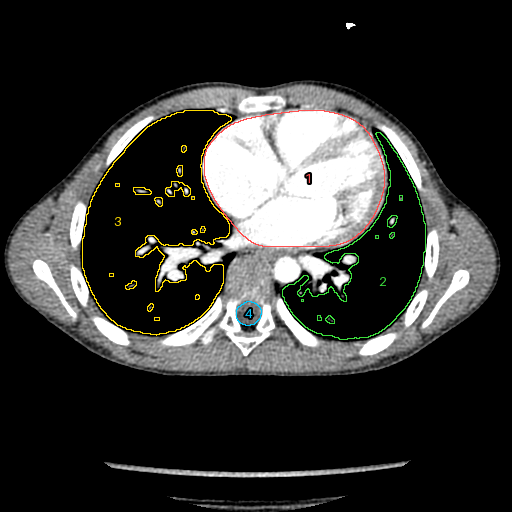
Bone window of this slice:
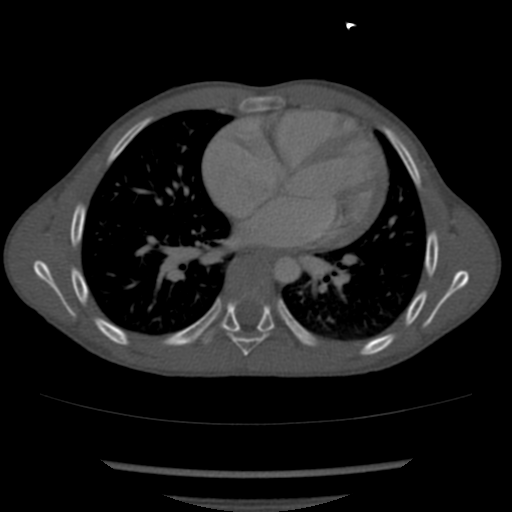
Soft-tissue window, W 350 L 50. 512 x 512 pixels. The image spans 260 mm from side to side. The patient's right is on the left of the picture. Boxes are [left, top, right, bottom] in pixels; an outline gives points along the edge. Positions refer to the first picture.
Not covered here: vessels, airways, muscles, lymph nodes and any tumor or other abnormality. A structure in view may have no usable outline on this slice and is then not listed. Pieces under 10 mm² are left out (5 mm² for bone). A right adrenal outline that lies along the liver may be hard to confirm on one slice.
Axial CT image, male, 8 years old, IV and oral contrast given.
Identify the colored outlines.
1: heart
2: left lung
3: right lung
4: vertebral canal
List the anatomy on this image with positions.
Vertebral canal: [236, 301, 261, 325]. The right lung is at outline 184,110 213,110 231,117 207,142 200,165 205,191 227,219 229,233 226,237 214,239 213,244 197,239 192,245 163,245 153,235 148,235 135,255 142,257 156,246 164,255 155,278 156,291 165,279 170,282 184,280 186,275 182,267 193,260 207,271 213,264 222,264 223,283 209,308 193,322 166,333 142,333 117,325 100,308 90,290 82,268 86,214 100,181 125,148 147,126 with a hole 172,181 186,185 190,193 185,196 180,187 173,196 169,196 165,189 171,186 with a hole 134,187 143,187 151,192 136,194. The left lung is at outline 376,132 380,132 397,153 415,187 425,223 423,265 411,299 389,325 368,337 339,339 305,327 288,308 282,289 307,275 308,279 297,292 300,296 307,288 316,296 327,292 331,286 342,300 346,300 343,289 351,277 348,269 358,261 358,257 354,253 345,253 338,263 332,263 324,255 358,239 370,228 386,202 390,171. The heart is at outline 298,110 342,114 365,128 383,164 381,199 365,228 346,242 329,246 258,245 237,230 214,200 204,176 205,151 216,135 234,122. The esophagus is at [259, 251, 276, 260]. Bone at outline 37,259 47,264 55,284 61,292 65,301 75,313 74,317 69,314 65,306 61,302 59,296 54,290 45,281 36,275 33,270 33,263; [70, 204, 85, 246]; [71, 268, 88, 304]; outline 95,318 101,318 119,328 125,334 128,342 125,345 123,345 112,341 98,329 94,321; outline 148,117 152,119 131,138 111,161 108,162 110,151 118,140 131,127; outline 218,298 221,301 220,311 196,339 184,345 171,345 165,343 165,341 169,337 189,327 201,319 212,308; outline 228,302 236,302 235,317 239,324 239,330 234,332 233,334 238,337 246,338 259,337 262,334 257,328 257,326 262,316 263,307 265,305 268,305 270,307 270,314 274,326 269,331 269,334 260,342 256,343 246,355 243,354 241,349 232,341 227,334 227,331 221,326 221,323 227,311 226,306; [241, 96, 284, 109]; outline 280,299 292,318 314,338 315,343 313,345 307,345 302,343 286,324 277,309 277,302; outline 386,334 392,334 394,338 391,343 385,348 370,355 364,355 360,352 370,340; outline 382,127 388,128 394,132 411,154 420,172 420,187 414,181 404,161 382,129; outline 423,291 427,293 423,307 417,317 409,325 407,325 405,322 405,315 407,310 414,298; outline 461,269 466,270 469,275 467,283 460,289 456,290 439,307 430,323 423,327 423,323 450,286 454,274; [425, 232, 439, 276]. Body surface (skin) at outline 298,80 340,84 380,104 409,129 448,187 484,222 497,246 498,276 486,300 464,321 410,357 364,373 322,376 165,375 121,365 93,353 51,324 16,292 1,262 1,251 12,228 24,212 122,116 164,92 189,84 232,82 265,86.